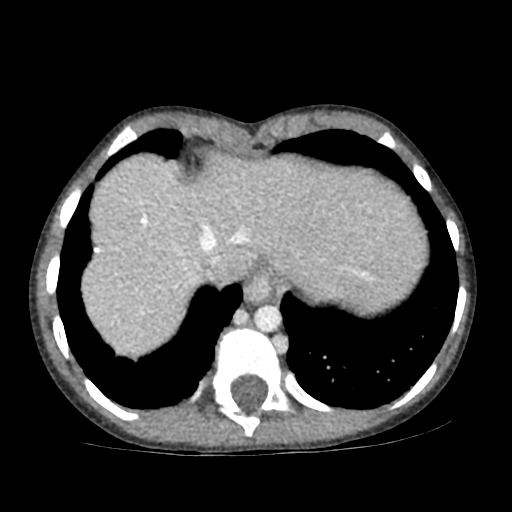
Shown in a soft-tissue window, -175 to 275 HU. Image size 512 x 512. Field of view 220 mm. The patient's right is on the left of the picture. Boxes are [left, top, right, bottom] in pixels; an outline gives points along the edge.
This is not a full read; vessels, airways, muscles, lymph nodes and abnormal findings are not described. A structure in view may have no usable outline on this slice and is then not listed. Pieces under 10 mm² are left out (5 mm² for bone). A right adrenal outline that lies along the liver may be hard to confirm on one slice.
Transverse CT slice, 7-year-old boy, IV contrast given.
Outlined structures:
Spinal canal: [233, 375, 265, 409]
Right lung: outline 89,188 87,227 91,251 79,275 79,297 91,327 111,349 112,358 124,358 136,364 169,344 181,331 192,303 202,289 212,288 223,294 229,286 240,288 239,304 217,334 209,367 190,395 170,405 130,407 105,395 84,372 68,342 58,305 60,255 68,225; outline 155,130 174,130 180,134 181,142 177,148 176,153 173,156 167,157 163,153 141,148 138,151 135,151 118,159 103,174 100,175 101,171 112,157 145,134 153,132; 24.7 cm²
Left lung: outline 324,130 355,132 392,151 428,194 445,223 455,254 457,296 453,318 439,350 407,389 375,407 359,409 331,405 301,386 288,364 290,337 284,325 282,301 289,295 313,309 332,308 370,322 386,318 405,304 420,285 432,261 430,231 412,196 397,180 378,168 361,163 338,163 279,148 288,141; 36.3 cm²
Heart: [180, 144, 204, 178]; 1.2 cm²
Esophagus: [244, 270, 273, 306]; 1.6 cm²
Liver: outline 204,146 252,156 293,154 337,167 367,168 386,178 412,203 425,232 427,259 413,288 387,311 364,317 338,304 310,301 287,278 260,267 243,280 229,285 196,286 178,326 156,348 139,355 128,355 115,349 93,324 82,294 82,278 94,252 90,223 94,191 113,168 139,153 174,160 182,174 193,179 206,167; 88.2 cm²
Bones: [46, 256, 59, 293]; [53, 316, 68, 357]; [59, 189, 79, 227]; outline 86,380 90,381 113,404 126,412 135,413 137,417 132,420 122,419 99,404 88,392 85,384; [108, 127, 136, 155]; [192, 387, 201, 399]; outline 244,328 261,333 273,346 280,371 279,387 285,396 288,408 262,409 261,406 268,394 268,384 257,374 247,372 233,379 230,383 230,393 239,409 234,413 245,417 253,416 259,420 250,436 245,434 240,424 220,409 223,406 216,400 213,384 218,371 220,342 229,332; outline 288,374 291,374 293,376 297,384 305,393 328,407 330,410 320,411 308,407 299,401 285,386 285,378; [379, 132, 394, 147]; outline 434,364 435,371 431,379 424,387 405,403 397,407 393,407 411,390 426,371; [413, 165, 430, 190]; [447, 220, 458, 249]; [452, 287, 466, 331]
Skin surface: outline 311,105 358,108 388,121 420,153 455,206 469,245 474,295 465,342 451,375 424,407 403,422 370,437 322,451 255,451 234,455 163,453 109,434 78,410 60,390 41,357 32,328 29,308 32,264 40,236 59,196 104,137 124,119 143,110 182,106 241,120 255,120